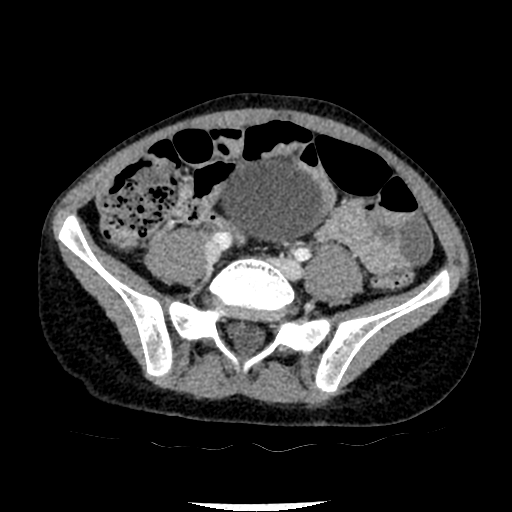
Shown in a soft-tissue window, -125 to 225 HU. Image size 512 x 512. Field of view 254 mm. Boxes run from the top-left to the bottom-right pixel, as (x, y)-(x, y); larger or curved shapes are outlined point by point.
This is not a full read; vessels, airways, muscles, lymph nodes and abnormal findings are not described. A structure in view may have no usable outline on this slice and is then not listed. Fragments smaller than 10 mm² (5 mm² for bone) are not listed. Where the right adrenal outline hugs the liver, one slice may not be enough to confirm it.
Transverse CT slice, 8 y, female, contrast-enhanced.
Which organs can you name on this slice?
Large intestine, small intestine and urinary bladder.
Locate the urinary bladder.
Outline (265, 159) (280, 159) (295, 164) (311, 174) (321, 190) (321, 208) (314, 225) (295, 239) (260, 239) (232, 222) (222, 211) (222, 196) (235, 171) (246, 163).
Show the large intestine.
Outline (163, 137) (171, 140) (183, 162) (177, 205) (146, 245) (132, 251) (114, 249) (98, 231) (95, 196) (113, 171); outline (211, 209) (215, 210) (229, 222) (244, 232) (248, 236) (248, 240) (243, 245) (238, 245) (228, 231) (216, 229) (209, 226) (205, 222) (205, 220); outline (316, 133) (323, 133) (357, 144) (380, 154) (392, 167) (393, 174) (372, 196) (353, 196) (341, 192) (334, 185) (320, 162) (314, 141); (369, 267)-(415, 290).
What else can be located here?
Small intestine: outline (271, 118) (285, 118) (312, 130) (317, 158) (336, 193) (336, 206) (342, 198) (374, 197) (392, 176) (400, 175) (417, 198) (431, 232) (434, 247) (429, 261) (421, 267) (399, 265) (374, 274) (346, 244) (337, 240) (317, 241) (312, 230) (322, 213) (323, 189) (312, 172) (282, 157) (262, 157) (238, 165) (200, 223) (184, 224) (172, 219) (181, 198) (182, 175) (189, 174) (193, 168) (184, 162) (171, 135) (185, 127) (239, 127)
Bones: outline (69, 216) (75, 218) (91, 252) (109, 274) (130, 289) (153, 298) (161, 307) (171, 348) (171, 363) (166, 372) (152, 375) (147, 371) (138, 328) (123, 298) (59, 238) (63, 223); outline (174, 302) (191, 306) (201, 312) (217, 312) (218, 316) (215, 321) (215, 328) (218, 337) (224, 347) (236, 359) (236, 362) (220, 349) (211, 336) (199, 338) (188, 338) (182, 336) (176, 329) (169, 311) (171, 304); outline (252, 259) (265, 262) (279, 271) (293, 292) (293, 298) (290, 302) (271, 310) (227, 304) (210, 289) (213, 280) (232, 263); outline (315, 320) (325, 320) (329, 324) (329, 329) (323, 338) (310, 350) (294, 349) (280, 343) (271, 352) (247, 368) (244, 368) (246, 362) (267, 349) (273, 343) (279, 330) (284, 324) (293, 323) (302, 325) (306, 322); outline (443, 271) (447, 272) (449, 278) (447, 294) (402, 314) (370, 336) (355, 353) (333, 391) (323, 390) (317, 385) (316, 375) (322, 356) (342, 322) (376, 315) (407, 302) (424, 290)
Skin surface: outline (237, 93) (310, 97) (352, 112) (415, 162) (439, 186) (459, 215) (477, 266) (479, 334) (473, 356) (461, 379) (427, 411) (401, 423) (376, 427) (279, 427) (143, 413) (115, 407) (94, 397) (64, 370) (50, 350) (38, 316) (37, 263) (42, 223) (52, 202) (89, 165) (129, 137) (193, 106)